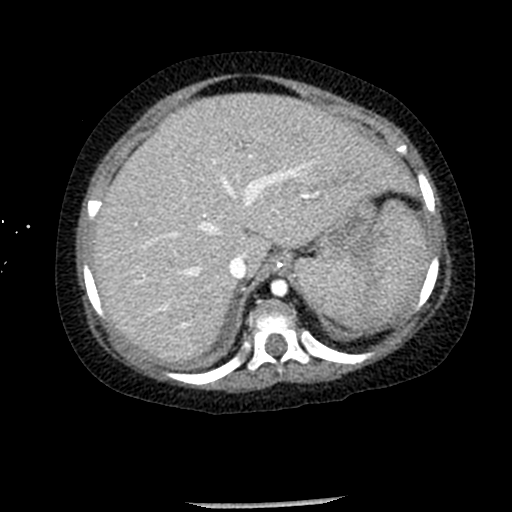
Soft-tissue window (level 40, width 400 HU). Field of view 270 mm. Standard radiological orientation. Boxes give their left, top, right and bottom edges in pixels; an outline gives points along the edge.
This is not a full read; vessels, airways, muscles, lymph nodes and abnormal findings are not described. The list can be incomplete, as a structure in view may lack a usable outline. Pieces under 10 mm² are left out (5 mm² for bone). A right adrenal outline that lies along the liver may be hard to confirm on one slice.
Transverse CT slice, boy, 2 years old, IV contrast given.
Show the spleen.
Outline (392, 200) (409, 209) (425, 242) (426, 260) (419, 289) (402, 316) (369, 329) (352, 330) (331, 319) (314, 304) (296, 280) (295, 265) (302, 259) (343, 258) (371, 232) (381, 206).
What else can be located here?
- Liver: outline (234, 94) (292, 98) (327, 112) (388, 156) (406, 173) (415, 188) (413, 193) (395, 188) (371, 193) (354, 202) (329, 225) (297, 247) (272, 244) (251, 277) (245, 257) (238, 253) (232, 255) (225, 268) (236, 285) (210, 345) (191, 359) (162, 359) (125, 337) (104, 309) (95, 280) (95, 247) (101, 208) (110, 186) (129, 157) (168, 116) (186, 104)
- Spinal canal: left=265, top=334, right=287, bottom=355
- Esophagus: left=273, top=250, right=294, bottom=269
- Stomach: outline (364, 198) (372, 202) (377, 208) (375, 221) (370, 231) (340, 258) (316, 257) (313, 247) (314, 239) (354, 204)
- Bones: outline (85, 267) (87, 267) (89, 270) (94, 281) (93, 282) (100, 303) (100, 314) (93, 306) (87, 293) (84, 279); left=88, top=200, right=101, bottom=216; outline (246, 340) (249, 341) (252, 345) (251, 350) (246, 359) (240, 365) (238, 365) (231, 371) (216, 380) (202, 384) (195, 384) (176, 379) (169, 375) (201, 374) (217, 369) (231, 361) (239, 351) (242, 343); outline (269, 316) (281, 316) (285, 319) (287, 325) (286, 327) (295, 333) (298, 347) (308, 358) (306, 362) (302, 362) (294, 358) (288, 358) (282, 361) (282, 357) (287, 351) (288, 344) (285, 337) (281, 333) (274, 331) (267, 335) (264, 343) (264, 350) (275, 361) (264, 361) (253, 369) (248, 366) (253, 363) (252, 360) (255, 355) (254, 337) (261, 330) (258, 327) (258, 320) (260, 321) (262, 318); outline (305, 331) (321, 344) (337, 352) (349, 355) (368, 355) (361, 361) (357, 361) (354, 363) (335, 362) (313, 355) (308, 350) (302, 340) (302, 334); left=397, top=144, right=406, bottom=153; left=419, top=175, right=434, bottom=210; outline (434, 260) (437, 261) (437, 273) (435, 281) (429, 295) (425, 301) (420, 305) (420, 294) (429, 267)
- Skin surface: outline (235, 51) (293, 54) (352, 74) (397, 98) (434, 139) (465, 208) (473, 243) (475, 281) (471, 311) (463, 333) (447, 356) (428, 372) (402, 383) (331, 402) (272, 411) (213, 414) (152, 403) (120, 393) (97, 379) (77, 356) (58, 309) (55, 253) (64, 193) (82, 146) (109, 109) (151, 75) (188, 58)